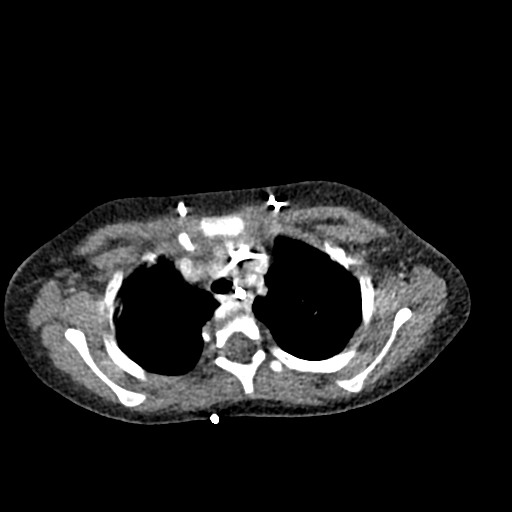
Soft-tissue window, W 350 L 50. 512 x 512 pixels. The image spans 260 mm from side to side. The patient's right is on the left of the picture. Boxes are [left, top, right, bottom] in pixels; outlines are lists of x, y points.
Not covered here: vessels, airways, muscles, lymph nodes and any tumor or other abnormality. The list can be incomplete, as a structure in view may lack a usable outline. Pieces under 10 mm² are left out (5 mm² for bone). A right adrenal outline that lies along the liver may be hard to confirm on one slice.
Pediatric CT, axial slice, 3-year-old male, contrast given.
On this slice:
- Right lung: outline 162,259 173,265 185,283 200,290 210,293 212,284 220,279 230,283 227,291 211,293 217,304 201,328 201,353 195,365 182,374 167,375 145,369 120,347 117,339 116,323 122,310 125,281 138,269 149,268
- Spinal canal: [223, 331, 257, 363]
- Esophagus: [229, 286, 253, 302]
- Left lung: outline 278,238 300,242 324,254 357,284 361,310 359,321 343,346 332,355 305,359 290,353 278,343 270,328 254,311 254,301 264,298 270,290 266,276 275,260 274,246
- Bones: outline 68,329 79,330 83,334 87,350 92,361 96,367 110,381 129,392 141,394 144,396 143,400 135,405 126,405 123,403 117,394 85,361 75,346 66,338 65,333; [104, 274, 121, 317]; outline 106,340 108,342 114,342 119,350 142,370 143,378 131,374 114,362 108,353 105,341; [179, 233, 193, 250]; [201, 216, 241, 235]; outline 259,350 263,352 264,357 256,367 251,378 252,390 250,392 246,392 241,380 235,374 218,365 215,362 217,358 223,357 233,363 234,362 242,365 250,365 253,362 254,355; outline 243,316 247,316 252,319 257,327 259,336 256,339 252,339 242,331 235,330 226,338 224,344 221,347 218,347 216,345 216,333 224,329 236,318 241,318; [271, 361, 281, 371]; outline 276,349 279,349 301,360 307,361 327,360 350,351 353,351 354,354 346,364 335,371 316,372 303,371 287,366 274,354 274,350; [325, 244, 354, 266]; outline 403,308 407,308 411,312 411,315 395,331 393,339 385,353 366,374 360,388 356,391 350,391 341,386 338,382 350,380 361,373 370,366 382,352 382,350 392,335 393,324 396,314; [360, 278, 374, 321]
- Skin surface: outline 309,180 339,182 371,195 445,255 467,285 469,311 455,337 416,377 373,403 339,413 307,417 231,417 168,424 130,423 85,409 44,384 26,364 1,324 1,294 21,262 99,204 132,196 275,186